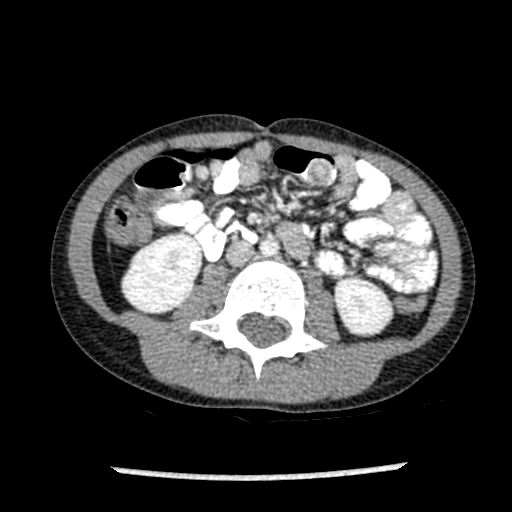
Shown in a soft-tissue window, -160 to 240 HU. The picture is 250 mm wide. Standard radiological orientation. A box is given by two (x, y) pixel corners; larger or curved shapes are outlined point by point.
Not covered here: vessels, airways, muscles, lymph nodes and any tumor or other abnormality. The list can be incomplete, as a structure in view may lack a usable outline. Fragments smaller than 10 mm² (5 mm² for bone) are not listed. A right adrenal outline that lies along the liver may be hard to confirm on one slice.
Pediatric CT, axial slice, 6-year-old male, IV and oral contrast given.
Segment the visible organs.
[{"structure": "small intestine", "location": ["outline (196, 139) (282, 141) (334, 148) (365, 159) (403, 187) (427, 217) (438, 251) (437, 275) (432, 288) (419, 295) (407, 296) (361, 274) (334, 278) (311, 261) (290, 253) (279, 237) (271, 232) (255, 242) (231, 235) (220, 257) (210, 261) (189, 230) (159, 224) (158, 198) (145, 188) (134, 187) (129, 179) (131, 169) (141, 160) (170, 146)"]},
{"structure": "large intestine", "location": ["(104, 192)-(155, 245)", "(393, 294)-(426, 316)"]},
{"structure": "right kidney", "location": ["outline (181, 233) (190, 235) (200, 250) (201, 261) (193, 287) (185, 299) (171, 310) (147, 313) (138, 309) (121, 289) (122, 277) (133, 255) (140, 248) (161, 238)"]},
{"structure": "left kidney", "location": ["(335, 281)-(391, 334)"]},
{"structure": "bones", "location": ["outline (260, 262) (281, 263) (295, 272) (307, 302) (303, 308) (302, 330) (324, 347) (297, 351) (291, 357) (270, 357) (263, 362) (259, 376) (256, 376) (252, 357) (245, 350) (228, 348) (221, 339) (191, 329) (190, 324) (217, 315) (224, 308) (230, 285) (236, 277) (251, 264) with a hole (251, 311) (286, 319) (293, 328) (292, 334) (284, 341) (263, 349) (253, 346) (236, 327) (236, 320) (243, 313)"]},
{"structure": "skin surface", "location": ["outline (206, 114) (230, 114) (259, 122) (289, 118) (328, 122) (393, 150) (438, 185) (453, 204) (467, 231) (473, 253) (475, 286) (463, 331) (451, 351) (434, 369) (403, 392) (373, 405) (344, 411) (291, 414) (257, 409) (211, 409) (175, 403) (119, 379) (82, 351) (58, 313) (50, 278) (54, 233) (66, 203) (90, 171) (125, 143) (159, 126)"]}]